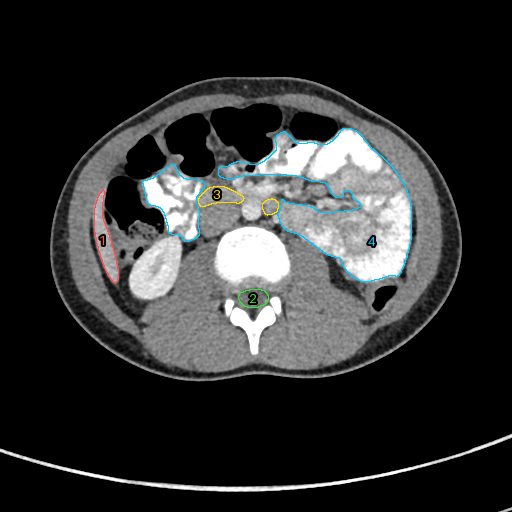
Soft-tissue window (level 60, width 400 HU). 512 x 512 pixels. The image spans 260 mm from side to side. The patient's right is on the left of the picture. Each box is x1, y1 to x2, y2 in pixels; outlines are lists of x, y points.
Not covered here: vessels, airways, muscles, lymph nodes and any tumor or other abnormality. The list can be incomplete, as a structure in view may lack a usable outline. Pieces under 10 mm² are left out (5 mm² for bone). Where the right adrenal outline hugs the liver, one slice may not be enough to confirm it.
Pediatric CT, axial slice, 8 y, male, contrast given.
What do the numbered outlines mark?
1: liver
2: vertebral canal
3: duodenum
4: small bowel
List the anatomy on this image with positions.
[{"structure": "liver", "location": ["outline [103, 189, 104, 195, 102, 203, 102, 216, 111, 240, 118, 268, 118, 279, 115, 283, 110, 279, 104, 268, 98, 251, 94, 232, 94, 207, 97, 197]"]},
{"structure": "large bowel", "location": ["outline [253, 102, 276, 104, 283, 111, 283, 125, 272, 136, 273, 149, 258, 161, 246, 161, 235, 151, 225, 149, 212, 134, 208, 143, 217, 156, 217, 164, 211, 174, 202, 178, 188, 177, 173, 161, 142, 179, 144, 200, 148, 206, 161, 212, 166, 231, 135, 260, 120, 266, 104, 216, 104, 203, 106, 184, 126, 150, 156, 128, 183, 116, 224, 106, 241, 107]", "x1=288 y1=110 x2=338 y2=142", "x1=364 y1=278 x2=402 y2=314"]},
{"structure": "right kidney", "location": ["x1=128 y1=236 x2=181 y2=300"]},
{"structure": "small bowel", "location": ["outline [171, 164, 175, 165, 179, 174, 184, 178, 202, 180, 205, 186, 196, 197, 199, 210, 199, 235, 189, 241, 184, 241, 178, 234, 169, 233, 164, 213, 159, 207, 148, 204, 145, 197, 142, 181, 152, 178]", "outline [342, 128, 356, 130, 393, 167, 409, 195, 411, 239, 404, 265, 397, 276, 360, 281, 346, 271, 338, 257, 326, 254, 302, 236, 287, 231, 279, 221, 277, 214, 281, 199, 311, 206, 320, 212, 359, 207, 348, 190, 342, 197, 335, 197, 324, 182, 295, 175, 243, 175, 232, 179, 218, 175, 220, 166, 236, 161, 250, 164, 263, 161, 276, 149, 275, 137, 280, 132, 285, 131, 299, 143, 326, 144]"]},
{"structure": "duodenum", "location": ["x1=198 y1=186 x2=244 y2=206", "x1=262 y1=198 x2=278 y2=215"]},
{"structure": "vertebral canal", "location": ["x1=238 y1=289 x2=268 y2=307"]},
{"structure": "bone", "location": ["outline [243, 227, 263, 228, 279, 239, 289, 261, 289, 270, 284, 276, 272, 282, 261, 276, 249, 275, 236, 283, 224, 278, 218, 272, 216, 267, 218, 244, 225, 234]", "outline [273, 297, 277, 297, 280, 301, 280, 312, 275, 315, 274, 322, 266, 326, 261, 331, 259, 335, 257, 353, 253, 354, 250, 351, 250, 343, 245, 330, 239, 325, 234, 325, 231, 322, 230, 317, 226, 314, 226, 300, 232, 300, 233, 309, 235, 307, 242, 309, 248, 317, 252, 321, 254, 321, 264, 307, 271, 305, 270, 300]"]},
{"structure": "body surface (skin)", "location": ["outline [231, 76, 295, 77, 328, 86, 408, 133, 443, 176, 455, 204, 461, 231, 461, 258, 455, 281, 431, 320, 407, 342, 380, 359, 345, 373, 316, 378, 247, 375, 206, 381, 175, 379, 142, 369, 106, 349, 79, 325, 62, 301, 52, 275, 50, 234, 58, 198, 79, 159, 108, 131, 174, 90, 201, 80]"]}]